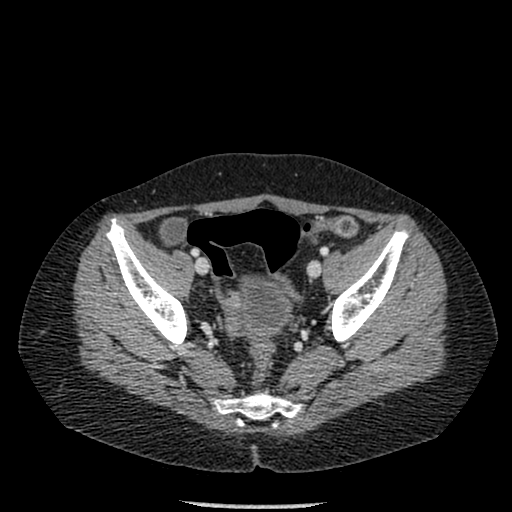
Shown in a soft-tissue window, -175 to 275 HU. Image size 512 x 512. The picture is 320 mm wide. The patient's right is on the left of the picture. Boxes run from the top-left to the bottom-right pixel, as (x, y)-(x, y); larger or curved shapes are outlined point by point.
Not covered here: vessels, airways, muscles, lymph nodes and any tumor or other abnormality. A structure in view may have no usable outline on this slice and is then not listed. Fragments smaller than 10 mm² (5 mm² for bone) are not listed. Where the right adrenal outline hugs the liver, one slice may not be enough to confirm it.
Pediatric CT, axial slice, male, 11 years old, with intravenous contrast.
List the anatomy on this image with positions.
Small intestine: (159, 217)-(184, 245)
Large intestine: outline (258, 207) (281, 210) (302, 219) (348, 215) (358, 222) (359, 231) (353, 238) (322, 231) (313, 240) (304, 239) (293, 258) (274, 274) (266, 269) (259, 248) (235, 245) (227, 252) (236, 277) (213, 277) (204, 255) (188, 244) (186, 225) (195, 218); outline (218, 291) (224, 291) (230, 294) (235, 301) (240, 331) (233, 337) (229, 337) (227, 334) (222, 308) (216, 297); (249, 340)-(273, 385)
Urinary bladder: (239, 278)-(290, 338)
Bones: outline (113, 219) (123, 229) (123, 235) (129, 247) (146, 272) (180, 303) (186, 319) (186, 333) (181, 343) (176, 345) (165, 337) (129, 292) (112, 243) (106, 235) (111, 229); (214, 394)-(299, 419); outline (395, 232) (403, 232) (407, 237) (402, 245) (393, 278) (383, 299) (354, 333) (342, 341) (337, 340) (331, 328) (331, 316) (335, 301) (372, 266)
Skin surface: outline (239, 152) (306, 154) (354, 168) (429, 209) (462, 244) (487, 292) (495, 319) (495, 343) (472, 391) (434, 437) (381, 457) (334, 469) (307, 473) (278, 473) (263, 469) (218, 473) (160, 463) (91, 439) (68, 427) (47, 403) (24, 363) (18, 337) (28, 292) (56, 239) (80, 213) (107, 196) (198, 158)